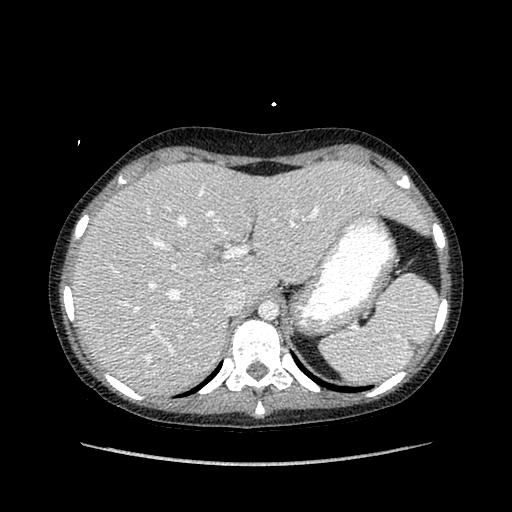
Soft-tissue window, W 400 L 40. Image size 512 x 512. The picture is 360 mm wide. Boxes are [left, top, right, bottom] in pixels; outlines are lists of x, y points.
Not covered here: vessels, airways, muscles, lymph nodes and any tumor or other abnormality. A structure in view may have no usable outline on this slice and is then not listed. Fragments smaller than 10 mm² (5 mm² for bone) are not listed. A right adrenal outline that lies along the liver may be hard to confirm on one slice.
Transverse CT slice, 13-year-old girl, with intravenous and oral contrast.
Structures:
Liver at outline 330,160 363,166 389,180 420,210 428,225 427,235 373,212 350,216 336,230 304,282 280,282 229,317 217,360 199,380 181,391 170,394 142,391 110,375 95,362 78,326 73,295 74,273 90,224 116,193 149,172 179,163 207,162 251,175 271,176. Spinal canal: [248, 362, 266, 378]. Stomach: outline 364,213 379,217 394,241 396,255 389,274 372,301 343,326 316,336 298,331 289,314 290,298 318,267 342,228. Spleen at outline 406,273 423,278 437,294 437,309 428,334 415,347 410,359 393,373 366,382 344,378 324,359 318,343 330,334 365,324 373,315 382,293. Skeleton: [63, 286, 74, 319]; [75, 215, 88, 237]; outline 107,375 113,377 126,385 139,396 141,396 141,398 131,398 116,389 107,380; outline 250,320 263,321 275,329 279,338 279,360 281,361 287,353 297,368 319,388 318,391 312,391 303,386 286,369 292,380 285,388 278,389 272,383 260,387 244,384 236,391 228,387 225,379 210,392 204,394 200,392 217,375 226,358 234,361 231,349 233,336 238,326 with a hole 255,358 269,368 268,373 259,381 245,371; [256, 403, 264, 414]; outline 399,372 403,372 404,376 395,385 374,396 368,395 370,392 379,387 383,382 393,376 395,373; [396, 176, 409, 188]; [433, 224, 444, 248]; [435, 300, 447, 332]. Outer skin contour: outline 183,126 260,134 310,128 349,128 382,140 413,167 444,209 455,232 463,266 463,295 449,346 433,372 409,397 385,409 335,421 253,429 196,427 161,423 134,415 103,399 78,376 58,339 48,298 50,263 60,230 76,203 120,157 159,132.